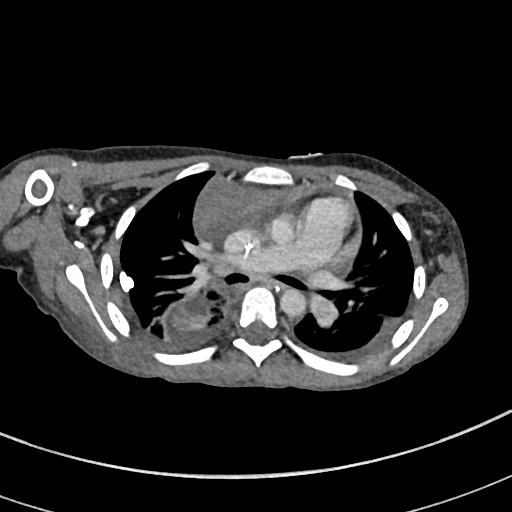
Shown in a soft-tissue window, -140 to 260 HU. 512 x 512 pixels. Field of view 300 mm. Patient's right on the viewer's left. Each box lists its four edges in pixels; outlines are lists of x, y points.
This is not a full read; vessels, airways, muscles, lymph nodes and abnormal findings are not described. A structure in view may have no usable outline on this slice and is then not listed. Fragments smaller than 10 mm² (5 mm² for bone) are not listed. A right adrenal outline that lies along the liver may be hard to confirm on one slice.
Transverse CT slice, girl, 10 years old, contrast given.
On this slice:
[{"structure": "right lung", "location": ["outline (204, 172) (210, 175) (193, 201) (192, 239) (181, 237) (179, 241) (183, 250) (158, 256) (161, 262) (190, 256) (193, 265) (184, 273) (156, 273) (151, 277) (152, 280) (186, 281) (173, 289) (156, 291) (151, 296) (154, 300) (160, 296) (168, 298) (164, 302) (153, 302) (145, 321) (132, 302) (138, 296) (133, 290) (134, 279) (120, 259) (124, 236) (135, 216) (165, 188) (183, 178)"], "area": "22.0 cm²"},
{"structure": "thymus", "location": ["left=242, top=202, right=266, bottom=214"]},
{"structure": "spinal canal", "location": ["outline (254, 322) (263, 323) (269, 330) (268, 338) (260, 344) (251, 344) (246, 334) (248, 326)"]},
{"structure": "heart", "location": ["outline (321, 192) (347, 197) (355, 207) (361, 228) (357, 252) (345, 279) (328, 289) (280, 269) (264, 255) (261, 247) (262, 228) (273, 214) (297, 200)"], "area": "25.0 cm²"},
{"structure": "esophagus", "location": ["left=268, top=280, right=287, bottom=294"]},
{"structure": "left lung", "location": ["outline (358, 194) (377, 203) (403, 237) (413, 267) (411, 287) (399, 314) (383, 311) (374, 314) (380, 322) (362, 345) (350, 349) (319, 349) (303, 341) (295, 331) (308, 315) (315, 321) (314, 333) (328, 330) (334, 334) (339, 329) (334, 326) (338, 319) (351, 312) (359, 312) (371, 292) (385, 287) (382, 283) (365, 283) (374, 270) (366, 269) (361, 273) (356, 269) (356, 259) (364, 242) (364, 221) (356, 201) with a hole (374, 230) (378, 232) (378, 243) (388, 249) (378, 268) (375, 259) (379, 249) (371, 247)"], "area": "22.2 cm²"},
{"structure": "bones", "location": ["outline (40, 169) (43, 170) (51, 180) (53, 184) (53, 191) (50, 198) (45, 203) (40, 205) (34, 205) (26, 197) (25, 186) (26, 182) (32, 173)", "outline (72, 265) (77, 266) (81, 272) (87, 295) (103, 324) (115, 336) (114, 340) (110, 339) (106, 335) (85, 296) (68, 279) (66, 275) (66, 269)", "outline (105, 254) (109, 255) (112, 263) (112, 276) (107, 287) (105, 287) (102, 282) (100, 268) (102, 257)", "outline (110, 302) (120, 311) (127, 322) (128, 332) (126, 335) (121, 333) (115, 327) (109, 316) (107, 307) (108, 303)", "left=116, top=208, right=135, bottom=237", "outline (205, 348) (213, 348) (213, 351) (207, 359) (200, 362) (186, 364) (168, 364) (160, 361) (156, 357) (156, 354) (180, 355) (196, 352)", "left=177, top=163, right=207, bottom=178", "outline (239, 338) (241, 338) (252, 346) (264, 346) (272, 340) (278, 340) (281, 345) (269, 353) (260, 362) (259, 365) (257, 365) (254, 360) (242, 349) (234, 345) (234, 341)", "outline (255, 288) (264, 288) (271, 294) (275, 313) (275, 324) (272, 327) (270, 327) (257, 316) (245, 326) (241, 325) (240, 323) (244, 299) (247, 293)", "outline (264, 167) (276, 168) (286, 172) (290, 176) (291, 182) (266, 183) (260, 181) (253, 181) (245, 178) (254, 169)", "outline (288, 341) (293, 345) (320, 358) (332, 362) (355, 366) (357, 369) (353, 373) (348, 375) (338, 375) (316, 369) (308, 365) (288, 343)", "left=336, top=176, right=354, bottom=189", "outline (438, 298) (444, 298) (447, 301) (448, 304) (446, 309) (431, 321) (411, 349) (397, 362) (392, 363) (392, 360) (414, 340) (425, 326) (432, 312) (433, 305)", "outline (409, 320) (412, 322) (411, 331) (405, 340) (395, 347) (392, 343) (394, 334) (401, 325)", "left=393, top=213, right=411, bottom=239", "outline (419, 267) (421, 267) (424, 271) (425, 282) (422, 294) (419, 297) (417, 297) (414, 292) (414, 273) (416, 269)"]},
{"structure": "skin surface", "location": ["outline (152, 144) (197, 146) (267, 157) (348, 152) (370, 156) (393, 167) (433, 195) (448, 210) (459, 229) (467, 261) (469, 292) (458, 328) (436, 352) (399, 375) (367, 387) (340, 391) (180, 383) (131, 375) (98, 361) (74, 343) (37, 306) (12, 274) (1, 270) (0, 169) (25, 154) (48, 148) (89, 149)"]}]